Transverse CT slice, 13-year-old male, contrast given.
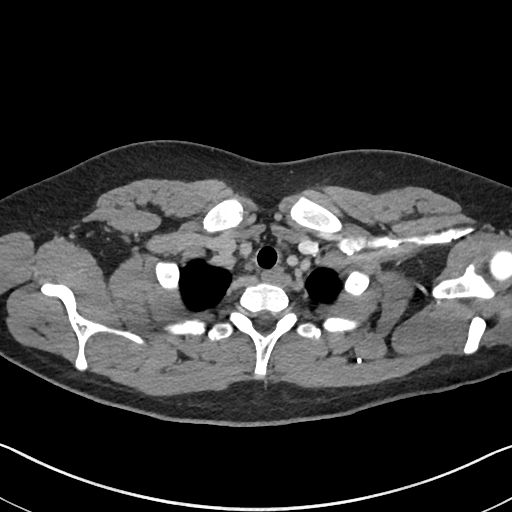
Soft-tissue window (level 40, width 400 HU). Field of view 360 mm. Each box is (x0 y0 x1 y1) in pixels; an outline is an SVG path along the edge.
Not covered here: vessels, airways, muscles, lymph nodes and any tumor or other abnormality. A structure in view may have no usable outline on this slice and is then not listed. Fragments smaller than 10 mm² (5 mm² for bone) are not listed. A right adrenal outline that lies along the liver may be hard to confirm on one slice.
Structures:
| Organ or tissue | Where |
|---|---|
| Spinal canal | outline M265 312L271 313L276 321L274 328L269 333L262 334L253 327L252 320L261 313Z |
| Right lung | outline M196 260H200L207 266L220 268L226 271L230 277L229 284L221 298L214 305L203 309H192L189 307L180 288V277L182 271L191 262Z |
| Left lung | outline M320 269L330 270L335 274L337 277V281L339 283V289L333 298L328 301L315 299L310 294L306 286V281L308 277L314 271Z |
| Esophagus | outline M276 265L282 268L281 274L274 280H263L261 278V273L265 270H271Z |
| Skeleton | outline M44 284L64 285L67 287L73 294L75 301V311L84 319L121 332H127L135 335L141 340V342L139 343L134 341L122 334L110 333L103 330L96 331L86 339L83 346V355L86 366L82 369L77 367L76 360L79 351L78 336L69 320L65 304L59 297L45 294L41 290Z; outline M159 263L176 265L178 270V278L175 287L167 288L160 283L156 274V266Z; outline M188 321H196L201 323L203 325V331L201 333L195 334L190 332L175 333L171 329V327L173 326L181 325Z; outline M226 200H235L240 204L242 208L240 212V221L236 225L229 228L209 231L204 227V218L212 208Z; outline M220 324H228L231 329L230 333L227 336L218 339H211L208 335L209 332Z; outline M234 312L244 315L251 322V326L263 337H266L272 333L275 330L278 322L286 314L292 313L296 318L291 327L281 334L275 341L269 354L264 374H257L255 372L256 346L252 337L242 331L231 320L230 317Z; outline M260 284H266L280 288L287 297V305L278 311H272L265 307L256 311H252L243 306L240 301L246 289L249 287H255Z; outline M303 197L316 203L333 214L339 221L341 225L340 228L337 231L331 232L327 235L318 229L310 228L297 222L291 215V209Z; outline M303 324H309L319 330V336L316 337L314 335L310 337L299 333L298 329Z; outline M329 318H340L353 322L354 325L348 329L331 331L324 326L325 322Z; outline M353 272H358L368 279V284L366 288L359 294H353L345 288L346 280Z; outline M470 265L473 266V272L481 277L493 292V295L491 297L484 298L478 296H459L450 298H438L433 294L434 289L443 281L461 277Z; outline M475 317L482 319L485 323V327L479 339L477 347L473 351L467 353L464 351V348L468 339L470 325Z; outline M501 251L509 252L511 259L510 275L503 279H499L496 277L491 269L492 259L498 252Z |
| Outer skin contour | outline M149 140L195 142L262 162H287L345 150H394L437 160L510 186L511 370L476 383L407 397L340 417L283 425L229 427L166 421L105 405L59 387L1 357L0 199L108 150Z |